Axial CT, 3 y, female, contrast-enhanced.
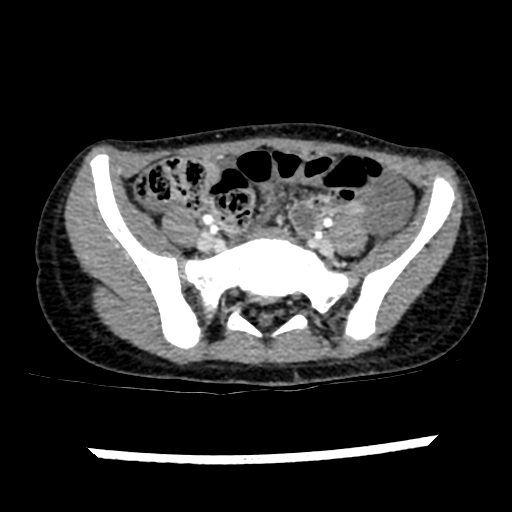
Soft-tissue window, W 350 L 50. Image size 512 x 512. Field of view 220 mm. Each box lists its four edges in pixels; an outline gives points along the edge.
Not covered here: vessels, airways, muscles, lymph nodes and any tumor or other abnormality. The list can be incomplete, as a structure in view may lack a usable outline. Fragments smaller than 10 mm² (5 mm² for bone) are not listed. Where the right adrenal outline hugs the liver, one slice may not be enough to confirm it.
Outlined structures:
- Small intestine: left=258, top=183, right=275, bottom=190; outline (366, 155) (382, 164) (383, 173) (375, 182) (375, 193) (366, 199) (365, 210) (359, 214) (329, 213) (320, 219) (319, 226) (313, 232) (306, 236) (301, 235) (289, 217) (290, 209) (294, 203) (303, 198) (325, 195) (329, 190) (355, 190) (365, 187) (369, 182) (369, 172) (364, 159); 5.0 cm²
- Large intestine: outline (249, 150) (286, 150) (306, 156) (329, 156) (335, 160) (345, 154) (357, 154) (365, 164) (367, 182) (359, 188) (341, 189) (276, 181) (257, 183) (252, 187) (255, 200) (249, 223) (244, 230) (234, 234) (228, 234) (221, 228) (206, 203) (203, 209) (190, 211) (175, 202) (141, 201) (133, 193) (133, 183) (139, 172) (158, 160) (174, 156) (197, 158) (211, 166) (213, 176); 18.3 cm²
- Bones: outline (102, 154) (108, 158) (114, 199) (130, 233) (148, 251) (174, 258) (176, 261) (180, 292) (199, 328) (198, 340) (191, 347) (180, 347) (165, 337) (159, 309) (150, 287) (101, 216) (90, 162); outline (259, 241) (287, 242) (312, 252) (329, 272) (344, 275) (348, 280) (347, 287) (323, 312) (300, 291) (264, 296) (238, 284) (226, 288) (214, 307) (207, 305) (201, 290) (187, 279) (186, 263) (211, 258) (223, 249); left=228, top=312, right=260, bottom=336; left=274, top=315, right=306, bottom=334; outline (437, 178) (445, 180) (453, 191) (454, 198) (448, 214) (440, 227) (389, 286) (377, 310) (374, 331) (365, 338) (355, 339) (346, 333) (346, 326) (348, 316) (360, 297) (366, 276) (396, 260) (412, 244) (424, 224) (434, 182)
- Skin surface: outline (294, 122) (338, 126) (390, 142) (432, 149) (448, 156) (463, 171) (481, 211) (488, 266) (477, 314) (463, 337) (449, 351) (419, 368) (398, 375) (266, 389) (129, 377) (88, 363) (58, 339) (48, 325) (38, 300) (35, 241) (40, 216) (53, 186) (81, 151) (110, 139) (160, 138) (234, 126)